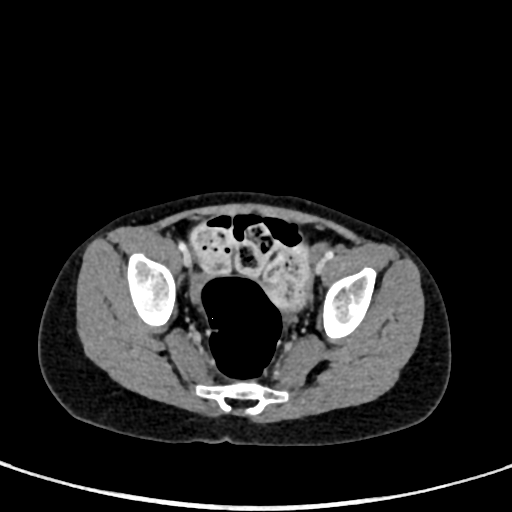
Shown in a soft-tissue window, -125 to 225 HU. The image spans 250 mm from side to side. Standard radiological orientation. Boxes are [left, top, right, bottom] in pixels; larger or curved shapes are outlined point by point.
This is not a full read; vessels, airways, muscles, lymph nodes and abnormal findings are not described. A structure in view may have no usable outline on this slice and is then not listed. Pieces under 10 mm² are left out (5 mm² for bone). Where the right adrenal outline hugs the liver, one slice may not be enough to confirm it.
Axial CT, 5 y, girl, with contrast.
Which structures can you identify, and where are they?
Large bowel at outline 248,212 266,213 300,223 308,246 327,242 328,247 316,260 305,284 306,305 300,311 290,312 282,308 268,288 250,275 237,272 207,274 190,246 190,232 203,220 218,214. Rectum: outline 221,274 242,275 258,281 281,310 284,321 281,340 272,363 260,379 227,379 218,373 210,358 208,324 200,303 200,289 209,278. The bone is at outline 134,254 141,254 147,259 162,265 168,270 173,279 175,288 173,307 167,320 160,325 151,325 144,321 132,300 128,282 128,265 130,258; outline 235,384 255,384 271,391 284,392 287,396 284,400 268,403 257,413 251,413 249,410 258,403 256,399 238,399 235,397 227,396 224,399 225,403 228,406 228,409 226,410 223,409 215,399 200,395 197,392 197,388 199,386 230,386; outline 365,268 370,268 375,273 373,289 367,309 352,331 341,337 331,337 324,328 324,303 328,291 338,281 358,274. Body surface (skin) at outline 221,191 262,192 311,200 384,230 417,255 432,275 443,299 451,341 447,386 429,415 400,431 351,443 249,447 156,441 89,424 74,418 63,408 47,386 40,369 38,332 46,300 68,257 89,236 124,214 186,196.